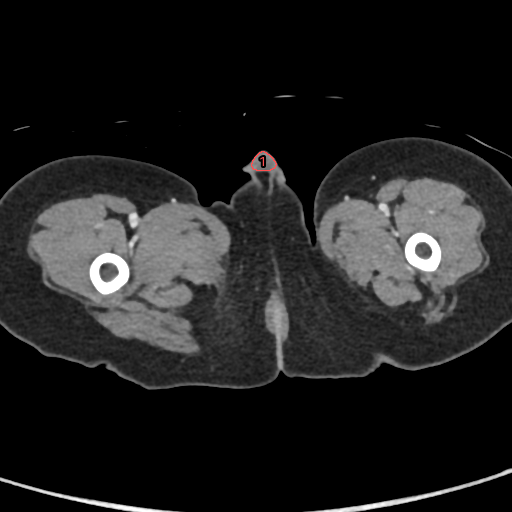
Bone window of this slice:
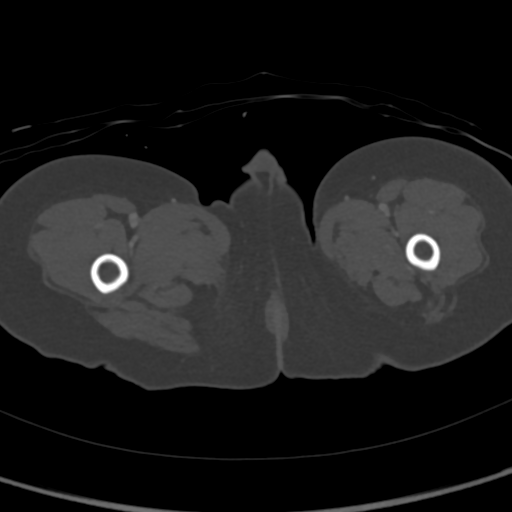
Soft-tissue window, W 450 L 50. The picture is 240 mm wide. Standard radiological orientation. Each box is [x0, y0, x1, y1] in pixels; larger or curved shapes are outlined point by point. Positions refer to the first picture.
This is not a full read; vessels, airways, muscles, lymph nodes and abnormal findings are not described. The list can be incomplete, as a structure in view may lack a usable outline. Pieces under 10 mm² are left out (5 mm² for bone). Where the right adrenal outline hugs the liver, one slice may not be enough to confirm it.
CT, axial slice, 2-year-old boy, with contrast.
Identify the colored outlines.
1: gonad (testis)
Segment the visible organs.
| Organ or tissue | Where |
|---|---|
| Gonad (testis) | [251, 151, 276, 170] |
| Bones | [90, 253, 128, 293]; [405, 233, 440, 271] |
| Skin surface | outline 408,136 433,138 466,148 510,178 511,324 454,359 422,369 385,367 357,377 312,379 290,376 243,389 198,385 154,389 105,369 52,357 1,329 1,192 49,162 84,154 147,162 181,177 193,188 200,203 208,206 234,192 250,178 250,159 259,149 265,148 276,158 298,194 305,224 313,239 314,200 324,177 343,158 365,146 |